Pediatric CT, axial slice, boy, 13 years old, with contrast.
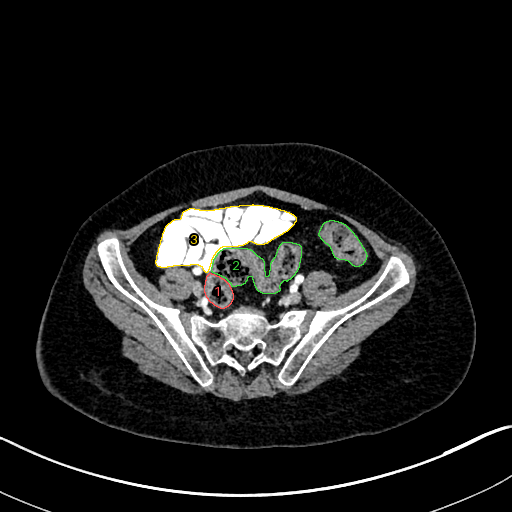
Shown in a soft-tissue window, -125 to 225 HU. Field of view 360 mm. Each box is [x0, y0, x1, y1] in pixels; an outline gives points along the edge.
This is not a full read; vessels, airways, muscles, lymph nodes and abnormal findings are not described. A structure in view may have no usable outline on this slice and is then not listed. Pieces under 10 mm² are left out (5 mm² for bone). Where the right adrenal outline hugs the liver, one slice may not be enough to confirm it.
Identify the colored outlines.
1: rectum
2: large intestine
3: small intestine
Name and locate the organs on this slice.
- Small intestine: outline 252,204 284,210 293,214 296,221 287,231 267,243 249,241 243,245 221,247 213,256 207,272 197,264 156,265 164,228 172,220 179,219 183,211 189,208 213,210
- Large intestine: outline 282,242 299,244 301,246 301,257 295,274 287,281 284,280 279,286 280,290 275,293 258,291 251,276 247,278 245,283 232,286 224,277 211,271 213,259 223,248 247,248 263,259 265,275 267,276 270,263; outline 329,220 334,220 345,224 354,233 367,255 363,264 354,266 347,260 334,257 330,247 318,235 322,224
- Rectum: [204, 273, 233, 308]
- Skeleton: outline 112,238 117,240 123,265 140,291 154,303 179,311 177,315 186,335 212,375 209,384 203,385 195,378 153,318 139,304 122,293 108,277 100,258 98,246 101,242; outline 291,311 305,312 297,326 299,337 284,351 277,364 261,361 249,368 243,376 235,367 224,361 212,364 204,349 192,338 191,319 194,316 217,324 234,314 255,314 273,326 with a hole 256,344 262,351 246,368 226,353 232,345 238,349 248,350; outline 392,257 398,258 403,264 408,275 408,282 379,301 345,319 312,355 297,378 288,385 283,383 279,375 293,351 309,331 316,313 344,308 363,297 380,278
- Outer skin contour: outline 282,142 323,146 360,162 400,193 438,232 463,280 475,320 473,356 456,390 434,409 387,433 311,447 266,446 259,449 202,447 150,439 104,425 59,400 40,373 36,338 64,256 85,220 147,173 188,152 232,144